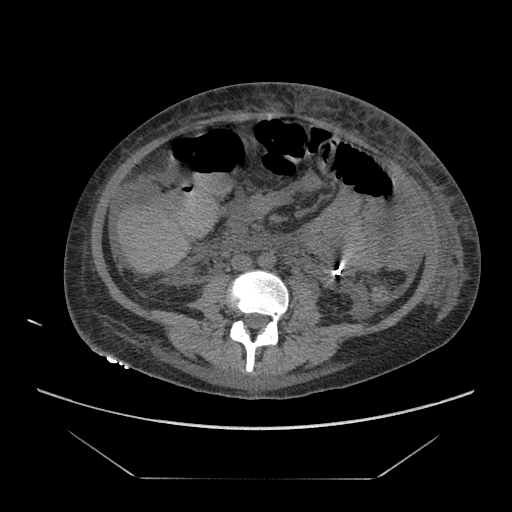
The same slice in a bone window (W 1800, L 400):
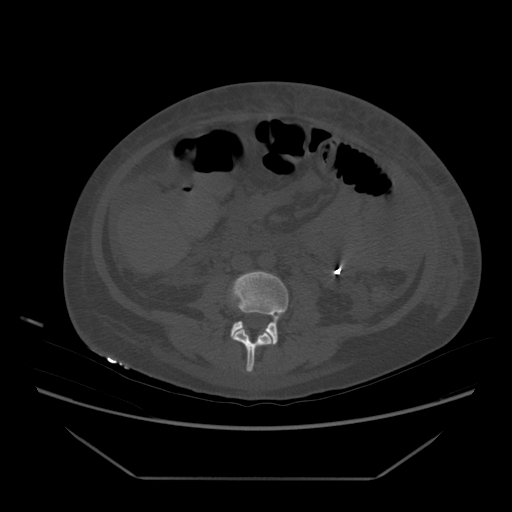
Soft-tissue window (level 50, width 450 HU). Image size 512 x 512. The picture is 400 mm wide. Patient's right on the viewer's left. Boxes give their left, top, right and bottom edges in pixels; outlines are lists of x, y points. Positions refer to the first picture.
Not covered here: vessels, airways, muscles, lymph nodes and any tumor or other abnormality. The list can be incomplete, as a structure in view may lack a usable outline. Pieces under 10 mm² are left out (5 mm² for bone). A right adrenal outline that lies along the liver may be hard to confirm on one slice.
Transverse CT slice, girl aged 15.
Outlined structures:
The small intestine is at outline (264, 117) (282, 117) (321, 126) (379, 161) (395, 178) (415, 212) (420, 236) (416, 259) (399, 271) (358, 273) (344, 290) (329, 287) (313, 275) (304, 262) (301, 246) (293, 231) (331, 202) (338, 184) (331, 182) (267, 215) (253, 216) (247, 203) (251, 196) (288, 183) (286, 179) (266, 172) (252, 150) (248, 125) (252, 120). Large intestine: outline (217, 126) (239, 128) (244, 137) (243, 171) (230, 192) (216, 204) (220, 210) (218, 222) (199, 241) (192, 243) (189, 251) (174, 264) (152, 272) (133, 268) (124, 257) (118, 238) (121, 209) (155, 195) (156, 184) (150, 174) (168, 167) (168, 145) (172, 139); left=370, top=283, right=391, bottom=305. Bones: outline (256, 271) (266, 272) (281, 281) (287, 292) (287, 306) (276, 321) (276, 342) (259, 345) (255, 348) (253, 366) (248, 371) (246, 369) (246, 348) (241, 342) (231, 337) (232, 326) (240, 321) (249, 339) (253, 342) (273, 320) (273, 317) (256, 311) (242, 311) (238, 306) (238, 299) (232, 294) (232, 287) (237, 278) (243, 274). The skin surface is at outline (250, 82) (307, 84) (358, 98) (407, 126) (439, 159) (469, 207) (477, 231) (481, 264) (471, 310) (448, 341) (398, 369) (349, 387) (293, 399) (237, 399) (192, 391) (123, 367) (91, 349) (81, 338) (66, 303) (64, 256) (72, 217) (88, 181) (122, 140) (156, 114) (196, 94).